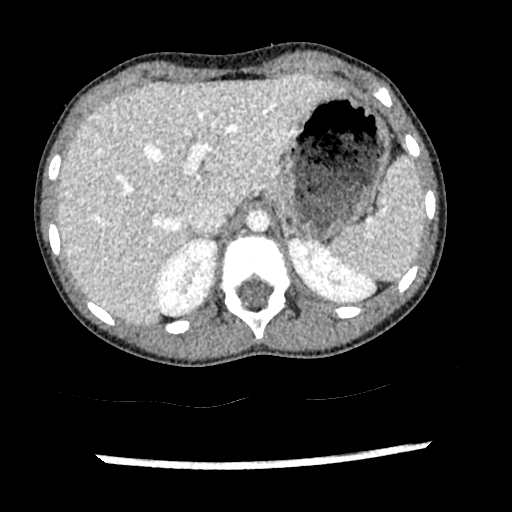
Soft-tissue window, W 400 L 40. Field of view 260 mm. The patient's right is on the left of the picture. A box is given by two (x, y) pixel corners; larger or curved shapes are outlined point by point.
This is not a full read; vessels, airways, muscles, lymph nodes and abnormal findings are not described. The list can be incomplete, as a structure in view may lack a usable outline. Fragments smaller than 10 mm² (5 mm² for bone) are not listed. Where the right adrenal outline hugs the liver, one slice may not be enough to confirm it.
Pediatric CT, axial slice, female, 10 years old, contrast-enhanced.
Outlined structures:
| Label | Position |
|---|---|
| Spinal canal | outline (253, 284) (259, 284) (263, 286) (267, 292) (265, 300) (258, 306) (250, 305) (245, 300) (245, 291) (249, 286) |
| Liver | outline (301, 74) (325, 78) (341, 86) (345, 92) (317, 99) (309, 105) (283, 152) (273, 178) (251, 191) (232, 213) (208, 201) (202, 201) (188, 211) (187, 220) (193, 234) (166, 257) (153, 278) (151, 302) (159, 320) (150, 324) (129, 323) (92, 301) (70, 268) (58, 218) (62, 167) (68, 149) (84, 122) (116, 96) (153, 82) (265, 80) |
| Spleen | outline (403, 153) (411, 160) (421, 187) (423, 233) (413, 261) (401, 276) (394, 280) (375, 280) (339, 257) (329, 243) (350, 227) (373, 216) (386, 171) |
| Stomach | outline (345, 95) (366, 103) (381, 115) (389, 137) (389, 155) (357, 220) (324, 239) (297, 236) (288, 208) (284, 157) (310, 106) (320, 100) |
| Pancreas | outline (279, 176) (283, 178) (284, 183) (285, 201) (287, 211) (289, 214) (287, 217) (279, 217) (276, 214) (272, 203) (262, 197) (262, 193) (265, 188) |
| Left adrenal gland | (281, 218)-(293, 238) |
| Right kidney | outline (193, 238) (215, 241) (217, 268) (213, 285) (205, 300) (194, 310) (178, 316) (166, 315) (154, 303) (156, 276) (162, 265) (186, 241) |
| Left kidney | outline (294, 238) (309, 239) (320, 243) (345, 264) (372, 280) (376, 285) (375, 291) (354, 302) (335, 301) (314, 292) (303, 282) (292, 263) (288, 245) |
| Bones | (48, 155)-(60, 179); (49, 224)-(60, 254); (87, 302)-(114, 324); (166, 320)-(188, 333); outline (252, 236) (263, 237) (276, 245) (282, 255) (289, 280) (283, 293) (285, 299) (283, 307) (267, 322) (260, 338) (256, 337) (253, 330) (240, 317) (228, 309) (222, 287) (224, 259) (228, 246) (239, 237) with a hole (254, 272) (274, 286) (267, 308) (257, 313) (244, 310) (234, 290) (236, 285); (336, 306)-(360, 318); (374, 88)-(391, 106); (398, 266)-(417, 292); (405, 135)-(419, 156); (425, 191)-(435, 218) |
| Skin surface | outline (284, 42) (321, 44) (374, 67) (396, 86) (423, 126) (439, 161) (446, 198) (443, 248) (428, 288) (416, 305) (383, 333) (357, 347) (324, 357) (256, 355) (213, 365) (180, 366) (146, 359) (106, 342) (85, 327) (61, 298) (36, 236) (36, 177) (42, 153) (57, 120) (85, 85) (131, 58) (155, 52) (228, 54) |